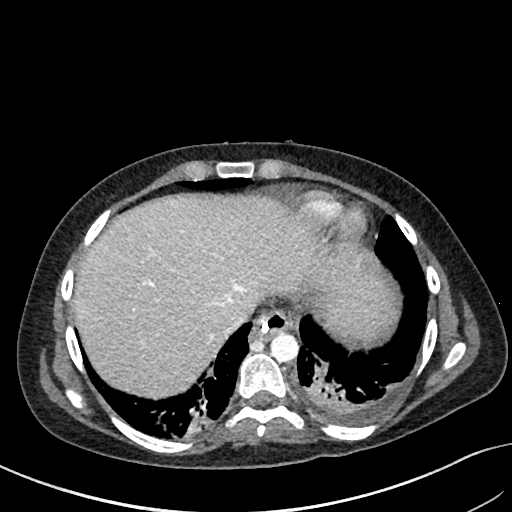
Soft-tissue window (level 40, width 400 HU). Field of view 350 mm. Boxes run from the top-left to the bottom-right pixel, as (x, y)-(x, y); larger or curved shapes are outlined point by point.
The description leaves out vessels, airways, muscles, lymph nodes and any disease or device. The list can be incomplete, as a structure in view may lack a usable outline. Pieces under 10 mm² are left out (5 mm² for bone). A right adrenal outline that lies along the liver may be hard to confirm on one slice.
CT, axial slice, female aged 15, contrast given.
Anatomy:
[{"structure": "spinal canal", "location": ["(250, 389)-(276, 408)"]},
{"structure": "right lung", "location": ["outline (244, 324) (250, 325) (248, 351) (239, 366) (235, 387) (225, 409) (215, 419) (204, 411) (195, 411) (180, 436) (158, 437) (136, 429) (107, 403) (88, 375) (87, 363) (117, 390) (152, 400) (168, 398) (178, 388) (188, 389) (203, 373) (209, 372) (222, 346)", "(180, 178)-(249, 191)"]},
{"structure": "left lung", "location": ["outline (385, 216) (393, 218) (417, 255) (428, 293) (427, 319) (419, 351) (408, 375) (390, 384) (380, 397) (356, 403) (326, 378) (326, 368) (322, 365) (315, 369) (308, 385) (300, 382) (296, 364) (301, 345) (299, 326) (308, 316) (351, 351) (368, 350) (391, 336) (400, 317) (396, 305) (400, 291) (375, 252) (378, 227)"]},
{"structure": "heart", "location": ["outline (312, 188) (334, 190) (351, 195) (363, 202) (370, 209) (374, 220) (374, 234) (371, 243) (367, 247) (362, 247) (354, 243) (326, 240) (318, 232) (314, 222) (296, 207) (300, 193)"]},
{"structure": "esophagus", "location": ["(253, 309)-(290, 342)"]},
{"structure": "liver", "location": ["outline (186, 193) (268, 197) (308, 218) (328, 243) (350, 244) (370, 250) (401, 288) (401, 315) (392, 337) (373, 349) (350, 349) (336, 342) (304, 307) (285, 296) (273, 296) (263, 299) (255, 307) (250, 316) (228, 335) (199, 377) (179, 393) (154, 399) (131, 394) (109, 384) (90, 361) (76, 323) (74, 288) (82, 263) (98, 236) (118, 216) (150, 200)"]},
{"structure": "bones", "location": ["(61, 270)-(73, 299)", "outline (68, 327) (70, 327) (73, 330) (77, 341) (77, 345) (81, 355) (81, 369) (79, 369) (74, 363) (67, 347) (65, 334)", "(67, 390)-(81, 407)", "outline (107, 211) (109, 211) (109, 213) (104, 225) (97, 235) (88, 244) (86, 244) (85, 237) (88, 230) (93, 223)", "outline (113, 418) (119, 420) (134, 430) (147, 436) (164, 441) (177, 442) (181, 444) (190, 444) (190, 446) (185, 449) (173, 452) (155, 451) (129, 438) (116, 426) (112, 420)", "(218, 162)-(253, 177)", "outline (280, 405) (282, 405) (289, 412) (292, 412) (297, 415) (302, 420) (302, 426) (300, 428) (296, 427) (290, 421) (281, 416) (275, 416) (263, 423) (252, 417) (244, 417) (239, 419) (232, 425) (229, 424) (230, 420) (245, 407) (249, 407) (254, 410) (264, 411) (276, 408)", "(239, 354)-(285, 398)", "(257, 425)-(265, 435)", "(323, 425)-(374, 440)", "outline (397, 215) (403, 219) (413, 230) (416, 236) (415, 243) (411, 242) (400, 228) (396, 219)", "outline (431, 320) (435, 321) (437, 329) (435, 343) (427, 361) (421, 370) (418, 372) (423, 359) (422, 352) (424, 338) (428, 324)", "(426, 266)-(440, 292)", "outline (459, 343) (463, 344) (464, 346) (463, 353) (456, 362) (449, 367) (446, 367) (445, 363) (450, 352) (454, 346)"]},
{"structure": "skin surface", "location": ["outline (286, 141) (336, 150) (378, 164) (408, 181) (432, 202) (476, 266) (499, 312) (510, 345) (510, 358) (497, 385) (476, 401) (384, 445) (339, 457) (258, 469) (170, 469) (141, 465) (81, 449) (49, 432) (33, 414) (22, 391) (16, 347) (22, 313) (38, 262) (66, 213) (92, 187) (112, 173) (167, 150) (221, 142)"]}]